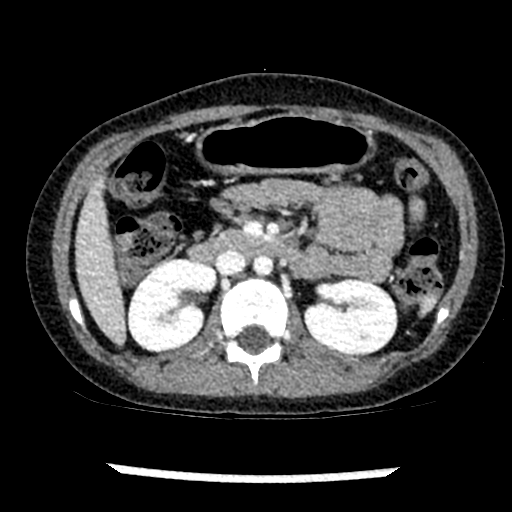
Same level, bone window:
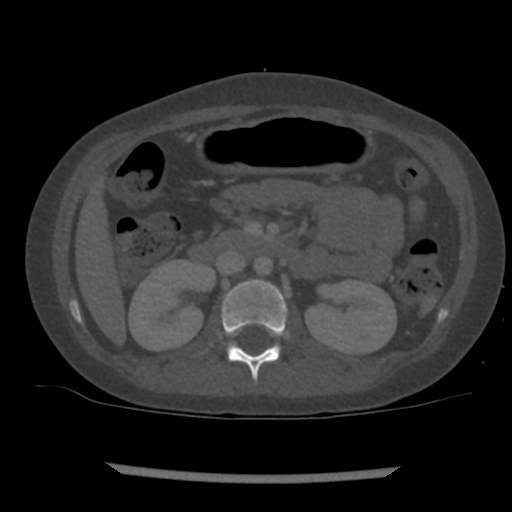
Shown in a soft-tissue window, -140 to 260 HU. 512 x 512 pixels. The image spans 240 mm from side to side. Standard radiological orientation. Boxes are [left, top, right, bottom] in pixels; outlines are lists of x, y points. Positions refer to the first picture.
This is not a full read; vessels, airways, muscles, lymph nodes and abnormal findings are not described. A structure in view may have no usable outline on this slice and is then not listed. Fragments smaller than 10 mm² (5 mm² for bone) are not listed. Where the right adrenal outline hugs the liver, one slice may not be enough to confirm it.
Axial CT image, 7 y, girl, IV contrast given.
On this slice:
Vertebral canal: [241, 329, 267, 352]
Liver: outline 99,179 103,182 108,242 123,307 125,339 122,345 112,342 93,319 80,291 75,269 75,240 80,210 88,190
Spleen: [419, 298, 435, 315]
Stomach: outline 279,113 308,114 357,127 371,135 376,151 360,167 335,173 225,175 206,168 199,161 195,145 205,130
Pancreas: [218, 229, 261, 260]
Duodenum: [187, 240, 221, 265]; [261, 241, 291, 258]
Small bowel: outline 270,176 301,179 319,186 337,182 367,186 379,196 389,192 396,195 403,205 410,195 418,194 426,202 425,225 417,235 405,235 404,245 393,259 392,269 382,283 343,274 330,274 311,281 299,280 291,273 288,261 315,238 317,219 309,209 303,206 297,209 271,206 259,218 236,224 209,204 210,197 216,196 223,188
Large bowel: outline 146,139 157,141 164,149 168,159 167,173 161,190 148,205 138,209 129,209 123,201 111,196 108,185 114,170 124,156 136,144; outline 159,211 177,214 184,227 177,235 171,250 153,262 132,288 125,290 120,283 117,267 114,224 120,216 125,214 143,219; [393, 157, 429, 191]; outline 424,234 433,235 439,242 440,252 435,262 443,279 443,290 439,299 426,296 419,304 414,304 411,310 404,314 397,303 394,283 406,264 405,253 407,245 413,239
Right kidney: outline 173,260 208,266 215,271 216,281 207,290 187,286 179,295 182,303 193,305 203,314 203,323 197,334 179,347 153,351 140,344 132,335 128,321 129,306 138,285 159,267
Left kidney: outline 346,280 360,280 380,287 391,296 397,310 398,321 393,336 379,349 364,355 347,354 324,345 313,337 304,319 306,309 318,298 316,287 319,284
Bone: [70, 300, 81, 321]; outline 247,280 263,280 272,284 283,294 287,308 285,323 287,336 272,335 262,325 256,323 244,326 232,336 225,333 221,318 224,295 229,289; outline 230,342 235,343 240,348 251,355 257,355 275,344 279,346 280,352 277,359 274,361 266,362 260,366 257,373 257,378 254,379 246,364 237,361 231,361 228,358 227,347; [438, 309, 447, 320]
Body surface (skin): outline 257,72 320,76 383,96 447,128 467,147 483,171 495,198 505,239 506,260 499,294 485,326 470,348 449,371 427,387 374,408 308,416 200,414 158,409 125,401 91,383 62,355 42,325 28,286 28,227 44,184 68,150 92,129 129,110 199,84